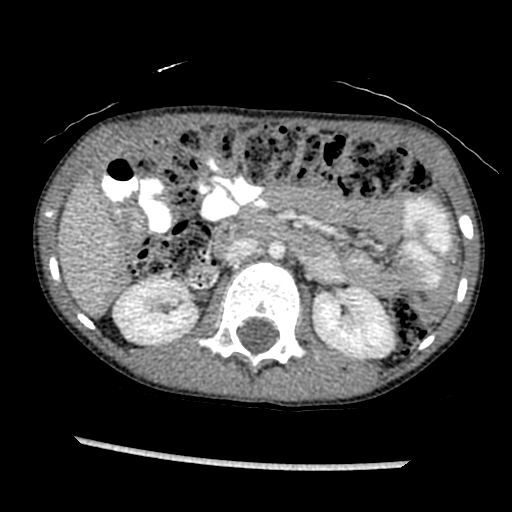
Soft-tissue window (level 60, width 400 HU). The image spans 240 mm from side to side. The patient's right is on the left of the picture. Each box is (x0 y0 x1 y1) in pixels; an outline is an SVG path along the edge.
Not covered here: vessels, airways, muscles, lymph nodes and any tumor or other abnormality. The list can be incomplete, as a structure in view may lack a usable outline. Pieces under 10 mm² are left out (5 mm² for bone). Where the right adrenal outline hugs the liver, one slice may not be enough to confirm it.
CT, axial slice, 5 y, male.
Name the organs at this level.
Spinal canal, liver, duodenum, small intestine, large intestine, right kidney and left kidney.
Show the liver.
Outline M92 167L97 171L96 182L103 203L124 245L119 283L105 311L97 318L83 309L68 290L58 253L62 212L74 186Z.
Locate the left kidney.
Outline M345 285L367 290L384 309L392 335V346L387 355L378 358L347 355L326 345L316 334L311 318L314 299L323 292Z.
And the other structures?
- Spinal canal: (237 316 279 352)
- Duodenum: outline M263 216L292 222L306 228L321 237L327 245L318 255L311 256L283 241L256 235H241L231 241L223 255L215 251L216 230L220 224Z
- Small intestine: outline M139 135H160L167 139L155 160V172L164 187L172 217L166 231H149L130 246L122 237L100 190L97 165L113 143Z; outline M238 172L248 184L256 187L290 183L327 189L358 200L381 201L398 194L418 195L437 186L451 210L460 240V267L453 290L448 293L428 288L376 295L354 283L328 286L314 281L306 273L303 261L318 257L329 242L360 248L381 264L390 260L391 250L362 231L329 223L293 208L257 215H232L221 220L206 217L201 212L206 196L198 188L199 180L207 176L230 178Z
- Large intestine: outline M209 121L303 123L379 134L414 148L429 164L433 181L419 193L398 192L387 198L362 199L330 187L294 181L255 185L241 170L230 176L204 174L197 178L195 187L203 194L199 214L215 227L211 244L220 263L216 282L209 289L196 291L183 279L167 274L125 281L126 252L146 234H165L173 226V209L157 171L160 152L184 128Z; outline M433 289L444 292L450 297V304L442 321L405 360L391 367H384L381 362L392 352L394 329L390 316L379 298Z
- Right kidney: outline M155 276H168L183 282L199 307V316L190 332L182 338L165 344L143 345L127 339L117 330L112 319V308L129 286Z
- Bones: (46 212 52 216); (49 257 59 279); (78 314 94 328); outline M266 262L282 268L293 280L299 298L294 336L303 353L300 356L291 355L284 363L274 358H263L254 365L247 355L240 352L235 351L224 357L218 351L214 352L208 346L201 345L200 340L212 338L218 332L223 314L222 303L235 277L242 271Z with a hole M255 315L272 320L280 336L266 352L253 357L240 343L235 330L243 319Z; (419 335 433 349); (457 278 467 301); (459 215 473 238)
- Skin surface: outline M177 105L396 115L422 122L438 132L452 147L463 168L479 209L484 237L479 294L473 312L456 340L416 375L379 397L313 408L168 393L126 377L92 353L57 317L38 280L33 254V221L40 194L69 147L98 120L121 112Z